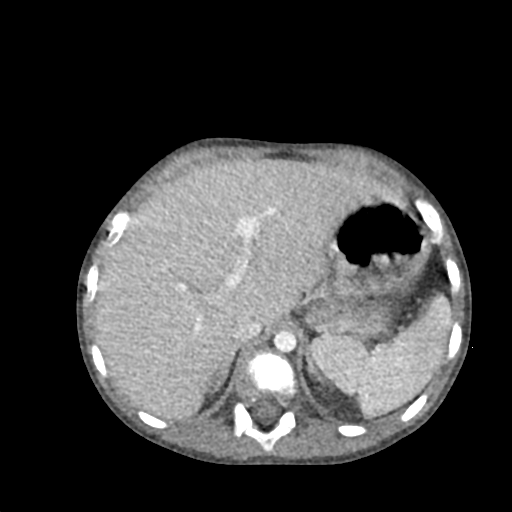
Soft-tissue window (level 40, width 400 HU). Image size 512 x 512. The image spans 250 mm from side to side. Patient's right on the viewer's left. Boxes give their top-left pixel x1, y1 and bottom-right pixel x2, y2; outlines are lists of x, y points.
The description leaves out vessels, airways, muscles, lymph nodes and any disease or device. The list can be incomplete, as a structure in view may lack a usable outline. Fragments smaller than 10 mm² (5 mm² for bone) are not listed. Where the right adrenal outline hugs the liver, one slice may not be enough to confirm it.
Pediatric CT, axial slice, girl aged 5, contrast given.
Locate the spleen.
Outline [437, 293, 445, 296, 451, 311, 449, 335, 439, 364, 426, 384, 407, 402, 373, 417, 364, 415, 357, 398, 339, 389, 321, 371, 310, 351, 311, 341, 323, 335, 349, 336, 359, 340, 369, 353, 377, 354, 419, 317].
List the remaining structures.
Spinal canal: x1=252 y1=396 x2=278 y2=422
Liver: outline [256, 160, 303, 162, 359, 174, 387, 186, 402, 202, 388, 197, 369, 197, 345, 209, 333, 222, 325, 239, 326, 276, 305, 290, 294, 306, 277, 320, 263, 323, 247, 318, 235, 325, 234, 344, 219, 363, 199, 411, 182, 418, 151, 413, 120, 393, 102, 353, 97, 304, 104, 267, 137, 211, 168, 184, 210, 166]
Stomach: outline [372, 199, 386, 199, 399, 204, 421, 224, 429, 246, 425, 264, 411, 288, 393, 302, 393, 318, 382, 335, 360, 337, 316, 331, 306, 322, 306, 314, 332, 296, 336, 283, 335, 263, 329, 246, 330, 231, 348, 209]
Right adrenal gland: x1=212 y1=352 x2=233 y2=393
Left adrenal gland: x1=305 y1=352 x2=325 y2=386
Skeleton: x1=87 y1=267 x2=97 y2=297; x1=92 y1=346 x2=105 y2=374; x1=107 y1=214 x2=129 y2=243; x1=139 y1=412 x2=165 y2=427; outline [239, 404, 243, 406, 249, 415, 251, 419, 251, 426, 255, 430, 263, 434, 268, 434, 274, 430, 279, 425, 282, 416, 288, 412, 290, 412, 293, 415, 295, 423, 287, 433, 280, 436, 272, 444, 271, 447, 267, 449, 258, 440, 245, 432, 242, 432, 239, 435, 236, 434, 234, 428, 235, 409, 236, 406]; x1=250 y1=354 x2=293 y2=391; x1=339 y1=426 x2=364 y2=435; x1=402 y1=396 x2=425 y2=420; outline [418, 201, 428, 204, 437, 213, 441, 224, 440, 233, 436, 233, 426, 223, 422, 213, 416, 204]; x1=447 y1=260 x2=459 y2=289; x1=449 y1=324 x2=461 y2=356
Outer skin contour: outline [211, 137, 361, 144, 400, 162, 439, 201, 453, 226, 467, 265, 471, 290, 470, 334, 465, 357, 449, 391, 432, 415, 413, 432, 380, 451, 344, 463, 230, 465, 194, 459, 162, 447, 128, 427, 105, 403, 88, 373, 78, 339, 76, 295, 87, 248, 113, 205, 154, 161, 181, 144]